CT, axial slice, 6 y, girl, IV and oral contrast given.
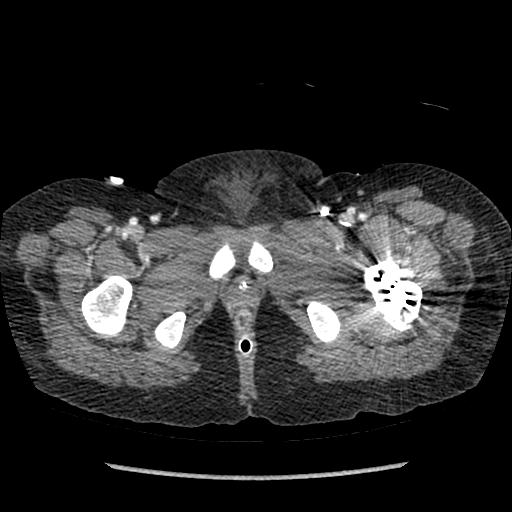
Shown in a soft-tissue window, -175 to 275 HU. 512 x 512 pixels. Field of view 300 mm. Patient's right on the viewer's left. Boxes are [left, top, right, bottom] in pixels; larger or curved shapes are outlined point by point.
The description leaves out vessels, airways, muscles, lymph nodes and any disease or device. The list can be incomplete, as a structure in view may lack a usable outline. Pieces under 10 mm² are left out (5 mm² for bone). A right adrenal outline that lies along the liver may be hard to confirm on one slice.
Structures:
Upper right femur at outline 112,276 120,276 128,280 132,286 132,293 122,327 114,335 105,336 91,328 83,313 81,302 87,293. Upper left femur: outline 387,260 395,262 409,274 417,282 422,292 422,304 419,313 404,330 395,329 388,324 383,313 378,309 376,300 364,280 364,273 368,267. Remaining bones at outline 176,312 182,312 185,315 183,330 177,344 173,347 167,347 156,338 155,330 161,322; outline 226,245 233,255 233,258 235,260 234,264 220,277 213,277 209,271 212,260 215,255; outline 254,242 260,244 270,255 272,261 272,266 270,270 261,271 250,264 248,257; outline 311,302 318,302 327,306 337,316 340,323 339,332 336,338 332,341 326,342 321,340 313,330 307,311 307,308. Body surface (skin) at outline 247,149 290,152 328,172 359,173 401,162 427,164 457,174 491,200 510,222 510,298 493,350 472,387 446,401 401,415 364,413 342,421 310,425 279,425 252,418 232,424 176,427 136,423 84,411 52,397 37,386 22,359 1,298 1,216 6,210 34,190 70,178 97,178 118,187 143,188 151,194 162,178 186,162 211,154.